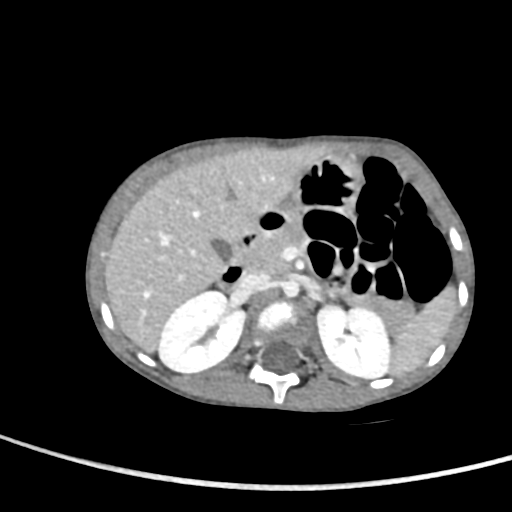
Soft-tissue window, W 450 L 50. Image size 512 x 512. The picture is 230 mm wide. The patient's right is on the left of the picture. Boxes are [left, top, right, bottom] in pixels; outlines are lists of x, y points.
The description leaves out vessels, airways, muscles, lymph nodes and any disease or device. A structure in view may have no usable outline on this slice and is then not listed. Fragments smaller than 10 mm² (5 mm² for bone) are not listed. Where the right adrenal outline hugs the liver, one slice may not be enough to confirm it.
Axial CT, 4-year-old female, contrast given.
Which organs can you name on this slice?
Liver, right kidney, gallbladder, duodenum, pancreas, spinal canal, stomach, small intestine, left kidney, large intestine and spleen.
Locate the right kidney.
Outline 207,290 221,292 230,310 244,312 241,335 227,356 204,370 188,373 170,369 158,354 162,329 175,309.
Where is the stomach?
Outline 332,154 345,156 355,165 360,180 357,193 349,203 341,207 301,204 295,194 295,185 298,179 312,164.
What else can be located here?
Liver: outline 299,146 325,146 331,150 307,165 285,196 262,209 255,222 235,240 222,235 209,237 207,243 221,266 218,274 209,285 170,311 161,326 153,352 139,347 117,321 110,306 106,283 112,244 130,208 158,180 195,161 233,152
Gallbladder: [210, 237, 234, 262]
Duodenum: outline 292,191 296,202 301,208 300,214 283,226 255,237 243,254 243,262 248,272 232,291 228,293 220,289 214,282 224,265 230,263 234,258 236,252 235,242 257,223 260,214 264,210 281,202; [324, 280, 333, 287]
Pancreas: outline 292,222 297,222 300,225 305,236 305,242 301,247 287,245 281,250 281,255 291,264 291,267 281,273 263,273 250,268 246,264 245,255 251,244 259,237 279,230; outline 345,292 355,297 377,298 385,301 404,303 409,305 413,309 414,314 397,331 389,331 384,320 375,310 365,305 351,305 344,301 341,296
Spinal canal: outline 273,342 284,342 290,344 297,351 299,354 299,363 294,369 286,373 279,374 272,370 265,370 262,367 262,352 266,346
Small intestine: outline 308,208 344,209 355,215 383,216 391,220 390,254 405,298 394,300 354,294 338,287 329,277 316,277 303,253 308,239 301,216
Left kidney: outline 326,304 339,306 345,311 355,306 363,307 379,316 390,348 385,375 379,378 356,377 338,368 328,358 316,321 318,312
Large intestine: outline 365,155 387,158 404,172 423,197 448,244 453,261 452,274 444,287 423,305 416,306 409,299 393,257 394,220 384,214 352,210 362,187 357,160
Spleen: outline 448,286 452,286 455,291 456,306 445,335 432,353 416,368 405,375 393,376 390,373 390,364 394,338
Bones: [101, 303, 113, 328]; [138, 353, 155, 365]; outline 256,364 259,365 262,369 272,372 279,376 294,373 299,379 299,381 296,384 290,385 286,389 281,403 277,403 274,401 274,390 269,384 257,382 250,377 250,373; outline 282,302 285,302 292,307 291,316 294,320 292,321 289,319 283,321 272,329 261,327 259,325 259,318 261,313 269,306 275,303; [370, 379, 392, 388]; [428, 344, 444, 365]; [450, 228, 462, 250]; [458, 282, 467, 305]
Skin surface: outline 304,135 357,135 397,142 423,161 452,204 471,249 474,295 467,328 446,365 420,387 381,403 346,412 301,412 204,405 154,383 125,364 100,335 86,293 86,257 90,239 112,192 140,164 181,144 226,136